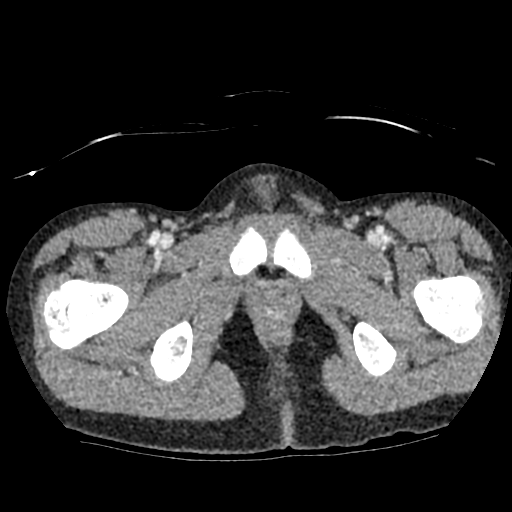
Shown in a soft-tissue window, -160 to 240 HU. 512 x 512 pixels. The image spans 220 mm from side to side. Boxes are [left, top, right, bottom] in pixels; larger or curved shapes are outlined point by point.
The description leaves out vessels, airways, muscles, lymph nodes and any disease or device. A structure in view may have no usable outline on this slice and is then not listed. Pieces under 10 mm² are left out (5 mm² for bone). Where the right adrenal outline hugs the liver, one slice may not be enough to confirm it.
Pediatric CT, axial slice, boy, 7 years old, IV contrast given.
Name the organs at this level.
Prostate gland, upper right femur and upper left femur.
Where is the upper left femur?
Outline 454,276 472,279 481,288 485,301 481,326 476,334 466,341 456,341 431,326 420,312 414,295 415,288 421,282.
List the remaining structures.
- Prostate gland: [260, 279, 284, 299]
- Upper right femur: outline 73,279 114,285 127,294 127,304 120,317 110,326 71,348 63,348 57,345 48,333 43,315 44,305 55,288
- Remaining bones: [150, 321, 192, 381]; [229, 228, 267, 275]; [273, 230, 311, 277]; [353, 322, 396, 375]
- Body surface (skin): outline 255,164 273,164 298,171 333,192 350,198 392,192 435,192 453,196 476,208 510,238 511,272 507,298 510,304 481,375 459,409 443,425 422,433 397,435 351,447 248,455 200,455 135,447 86,435 66,424 49,405 25,365 6,310 6,295 14,268 35,233 57,215 87,204 137,202 185,208 199,201 228,175